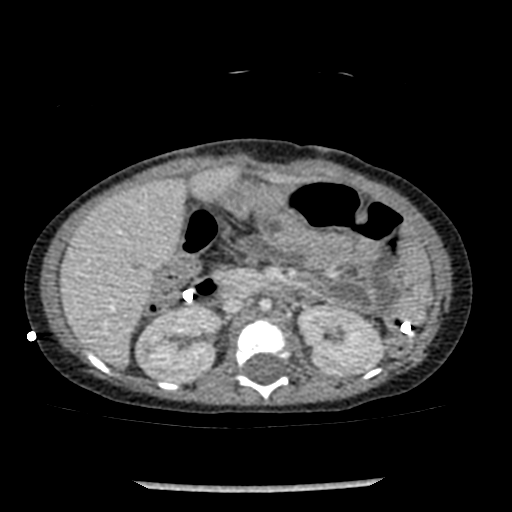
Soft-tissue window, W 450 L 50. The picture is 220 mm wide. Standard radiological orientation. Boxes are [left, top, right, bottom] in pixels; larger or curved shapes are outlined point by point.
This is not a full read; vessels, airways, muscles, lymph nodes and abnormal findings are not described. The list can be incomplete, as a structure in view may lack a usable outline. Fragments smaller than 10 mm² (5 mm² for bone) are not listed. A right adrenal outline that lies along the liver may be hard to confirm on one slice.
Axial CT image, female, younger than 2 years, IV and oral contrast given.
On this slice:
[{"structure": "liver", "location": ["outline 226,163 291,176 331,177 277,183 241,173 216,197 198,200 189,195 183,207 175,249 171,257 151,273 148,297 129,337 127,365 118,369 102,361 78,339 62,305 60,269 75,230 92,210 117,194 159,180 190,176"], "area": "31.3 cm²"},
{"structure": "right kidney", "location": ["outline 181,307 202,307 219,316 221,325 213,335 175,337 172,340 178,346 210,343 215,350 215,359 208,370 191,381 171,383 153,379 136,362 136,342 151,320 168,310"], "area": "9.1 cm²"},
{"structure": "large intestine", "location": ["outline 243,175 276,185 283,194 282,204 272,209 261,209 247,220 224,210 221,213 221,231 200,256 200,272 177,290 175,304 144,320 142,316 152,292 153,275 176,253 186,209 222,196", "[384, 333, 413, 359]"], "area": "11.6 cm²"},
{"structure": "duodenum", "location": ["[177, 274, 222, 306]", "[256, 278, 307, 304]"], "area": "3.6 cm²"},
{"structure": "pancreas", "location": ["[212, 266, 267, 297]"], "area": "2.4 cm²"},
{"structure": "small intestine", "location": ["outline 328,179 355,186 368,201 378,199 393,206 416,229 429,259 433,284 431,309 416,339 404,331 389,331 380,318 366,316 340,303 322,300 308,305 309,290 298,282 293,264 263,263 234,249 236,238 258,230 253,221 258,212 279,210 284,205 285,193 280,185"], "area": "34.4 cm²"},
{"structure": "spinal canal", "location": ["[243, 351, 285, 385]"]},
{"structure": "left kidney", "location": ["outline 324,303 351,310 374,327 384,348 383,357 376,365 352,377 337,378 313,364 308,343 298,325 298,316 305,309"], "area": "8.7 cm²"},
{"structure": "bones", "location": ["[88, 354, 108, 372]", "[159, 382, 177, 389]", "[236, 320, 284, 365]", "outline 238,376 244,376 250,381 260,386 270,385 282,377 287,378 287,383 275,387 266,398 251,386 242,385 237,378", "[364, 368, 380, 378]"]},
{"structure": "skin surface", "location": ["outline 242,138 284,140 351,154 413,184 451,221 469,262 471,304 456,345 443,363 421,383 403,393 336,412 190,414 136,407 102,397 69,380 42,353 30,332 24,281 30,252 48,223 83,192 132,164 189,146"]}]